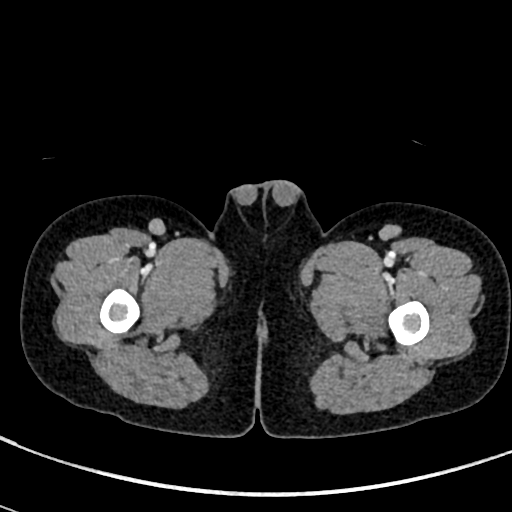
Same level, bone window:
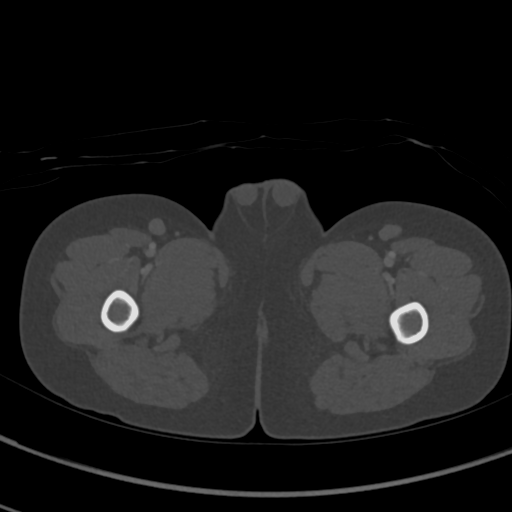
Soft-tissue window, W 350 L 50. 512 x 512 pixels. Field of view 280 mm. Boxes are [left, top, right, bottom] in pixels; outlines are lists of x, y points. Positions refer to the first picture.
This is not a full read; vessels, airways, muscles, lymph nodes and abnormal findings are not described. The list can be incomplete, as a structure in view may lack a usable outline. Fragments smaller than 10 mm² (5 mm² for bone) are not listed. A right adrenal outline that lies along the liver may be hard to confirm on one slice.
Pediatric CT, axial slice, 6-year-old boy, contrast given.
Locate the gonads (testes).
At [237, 186, 257, 205]; [272, 182, 298, 206].
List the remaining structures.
- Skeleton: [100, 289, 139, 332]; [388, 301, 429, 345]
- Outer skin contour: outline 267,180 284,180 297,186 315,215 327,224 373,204 408,202 451,212 479,228 494,244 510,270 511,284 510,358 489,392 461,411 378,433 329,439 288,439 254,429 237,437 216,438 166,433 131,425 73,405 43,385 31,369 22,347 20,302 30,253 42,232 57,217 91,200 143,194 175,202 198,218 209,221 219,213 233,189